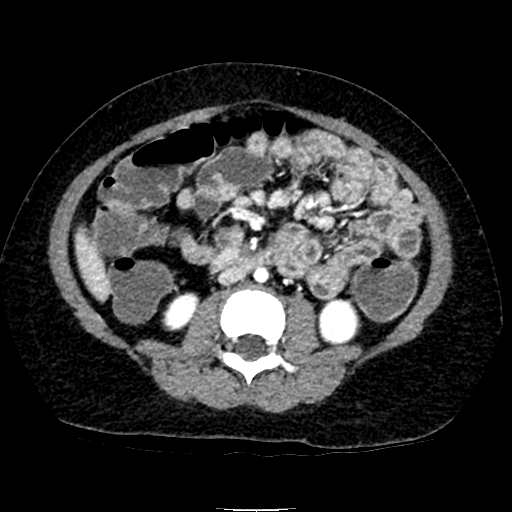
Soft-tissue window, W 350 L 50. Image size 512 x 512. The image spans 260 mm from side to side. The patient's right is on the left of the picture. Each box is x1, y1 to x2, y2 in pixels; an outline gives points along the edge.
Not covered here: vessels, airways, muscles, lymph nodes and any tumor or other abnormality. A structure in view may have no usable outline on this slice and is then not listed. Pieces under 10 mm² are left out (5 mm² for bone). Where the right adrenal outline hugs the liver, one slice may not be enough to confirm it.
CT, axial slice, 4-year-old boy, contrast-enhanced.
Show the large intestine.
Outline [269, 109, 295, 116, 300, 130, 295, 134, 275, 137, 253, 131, 239, 141, 216, 147, 213, 156, 183, 177, 178, 190, 163, 206, 143, 212, 160, 223, 168, 223, 174, 228, 185, 227, 186, 234, 179, 247, 146, 246, 133, 252, 136, 259, 164, 264, 172, 274, 173, 284, 146, 322, 131, 325, 118, 319, 108, 283, 108, 262, 95, 248, 88, 232, 98, 206, 96, 190, 101, 179, 127, 155, 175, 129, 200, 121, 250, 115]; outline [379, 256, 393, 261, 413, 260, 420, 264, 417, 288, 411, 302, 403, 312, 386, 321, 373, 321, 367, 317, 352, 297, 349, 289, 356, 270, 369, 259].
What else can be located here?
Liver: outline [79, 225, 83, 226, 91, 246, 102, 260, 104, 265, 108, 295, 107, 298, 103, 301, 96, 298, 88, 289, 79, 268, 75, 250, 75, 234]
Right kidney: x1=162 y1=293 x2=198 y2=330
Small intestine: outline [309, 129, 328, 132, 346, 145, 362, 148, 388, 163, 423, 213, 421, 245, 415, 255, 402, 258, 385, 246, 381, 253, 354, 265, 341, 290, 329, 298, 315, 296, 302, 280, 280, 273, 276, 265, 278, 250, 270, 240, 283, 224, 299, 224, 321, 244, 319, 260, 323, 263, 363, 238, 347, 228, 349, 222, 363, 220, 380, 209, 370, 204, 367, 194, 355, 202, 341, 202, 331, 197, 324, 206, 314, 198, 314, 193, 325, 190, 334, 177, 335, 166, 330, 159, 299, 170, 274, 155, 272, 175, 224, 201, 207, 219, 200, 217, 192, 207, 182, 208, 176, 204, 178, 193, 184, 188, 192, 188, 200, 168, 223, 149, 243, 146, 257, 133, 276, 140]; x1=181 y1=226 x2=244 y2=265; x1=315 y1=216 x2=334 y2=229
Duodenum: x1=210 y1=264 x2=222 y2=273; outline [269, 247, 273, 247, 276, 250, 275, 262, 272, 265, 261, 264, 253, 269, 246, 269, 240, 266, 231, 265, 235, 260, 240, 257, 251, 256]
Left kidney: x1=319 y1=299 x2=358 y2=343
Skeleton: outline [238, 291, 263, 292, 273, 296, 281, 304, 284, 313, 284, 326, 281, 335, 274, 344, 268, 343, 264, 337, 256, 333, 243, 333, 234, 339, 229, 337, 222, 329, 220, 324, 222, 310, 232, 294]; outline [227, 352, 238, 355, 244, 361, 255, 361, 273, 352, 286, 363, 289, 364, 293, 369, 288, 370, 281, 363, 279, 363, 272, 368, 266, 368, 259, 371, 252, 377, 248, 383, 245, 376, 240, 371, 225, 363, 223, 360, 223, 355]
Outer skin contour: outline [216, 62, 294, 66, 362, 86, 414, 121, 441, 150, 459, 176, 487, 239, 499, 286, 501, 322, 491, 353, 474, 387, 452, 418, 434, 433, 404, 445, 346, 451, 293, 443, 111, 435, 82, 429, 64, 421, 37, 387, 22, 358, 1, 300, 1, 242, 30, 186, 68, 135, 112, 98, 162, 74]